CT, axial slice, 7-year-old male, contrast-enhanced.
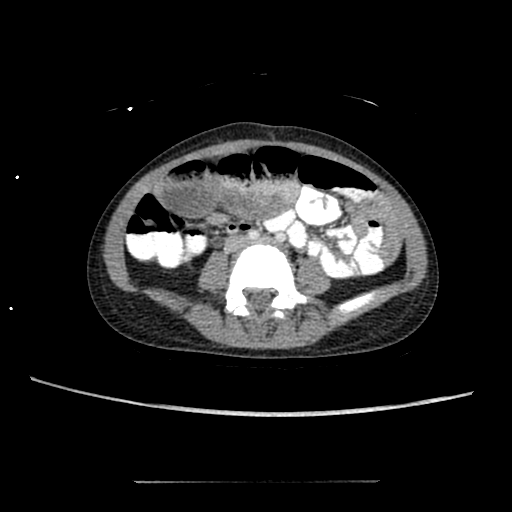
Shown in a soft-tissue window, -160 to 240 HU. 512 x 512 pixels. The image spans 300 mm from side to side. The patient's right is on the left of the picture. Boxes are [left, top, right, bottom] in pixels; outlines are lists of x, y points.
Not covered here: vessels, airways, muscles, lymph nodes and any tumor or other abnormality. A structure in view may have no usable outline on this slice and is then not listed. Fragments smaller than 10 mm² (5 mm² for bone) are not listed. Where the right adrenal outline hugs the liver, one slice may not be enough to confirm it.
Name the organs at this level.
Small intestine and large intestine.
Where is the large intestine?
Outline 263,144 302,152 295,171 301,188 292,205 265,218 242,219 218,209 201,219 190,219 190,222 206,225 207,242 199,256 175,267 165,269 157,259 142,263 129,255 125,246 128,218 136,202 168,169 191,158 210,159; outline 232,221 250,222 252,226 249,231 245,232 226,232 226,225.
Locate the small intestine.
At [204, 211, 229, 225]; outline 308,153 361,172 375,182 391,202 401,224 402,246 393,262 382,271 361,277 331,278 316,259 296,250 286,233 269,232 264,227 263,221 281,214 299,199 302,183 298,169.
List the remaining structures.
- Bones: outline 258,245 269,246 283,255 291,270 296,291 306,298 304,302 296,302 291,308 275,308 271,305 279,293 275,288 245,287 241,291 246,300 244,306 248,313 246,315 234,314 232,310 227,309 226,293 233,268 244,251; [340, 294, 371, 311]
- Skin surface: outline 236,122 296,126 334,136 371,158 406,191 427,225 438,268 435,300 428,315 413,332 387,347 355,355 316,359 237,359 143,345 119,333 102,317 88,287 87,259 92,235 110,201 142,167 168,148 200,132